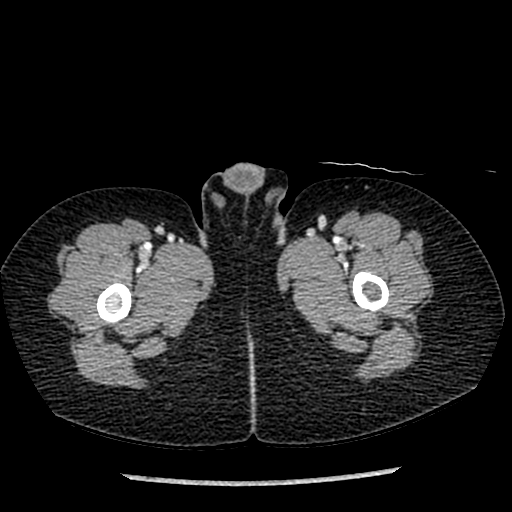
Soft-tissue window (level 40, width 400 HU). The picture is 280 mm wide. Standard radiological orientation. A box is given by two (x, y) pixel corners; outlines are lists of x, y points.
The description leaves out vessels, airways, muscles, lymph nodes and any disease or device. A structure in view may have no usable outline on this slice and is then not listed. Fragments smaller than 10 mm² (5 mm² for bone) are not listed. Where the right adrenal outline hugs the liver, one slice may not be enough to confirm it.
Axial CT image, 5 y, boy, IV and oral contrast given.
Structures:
The gonad (testis) is at (211, 192)-(225, 207). The bones are at (96, 283)-(131, 322); (352, 271)-(389, 310). The skin surface is at outline (240, 163) (279, 171) (294, 191) (342, 176) (389, 178) (422, 191) (453, 214) (487, 259) (503, 304) (495, 344) (474, 386) (459, 398) (393, 429) (330, 445) (278, 447) (249, 440) (172, 449) (125, 441) (61, 418) (40, 393) (16, 344) (1, 298) (1, 261) (38, 217) (71, 196) (100, 188) (138, 187) (162, 190) (195, 202) (213, 175).